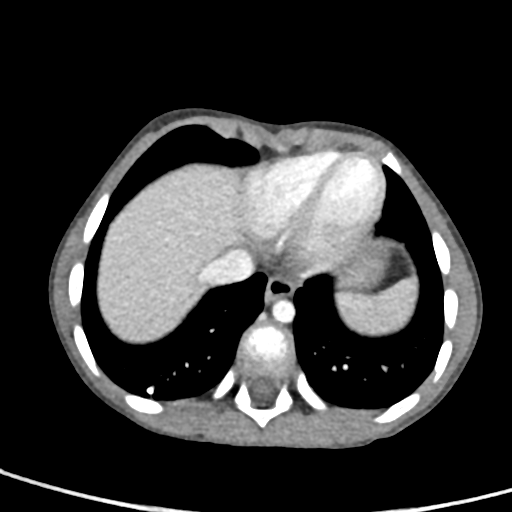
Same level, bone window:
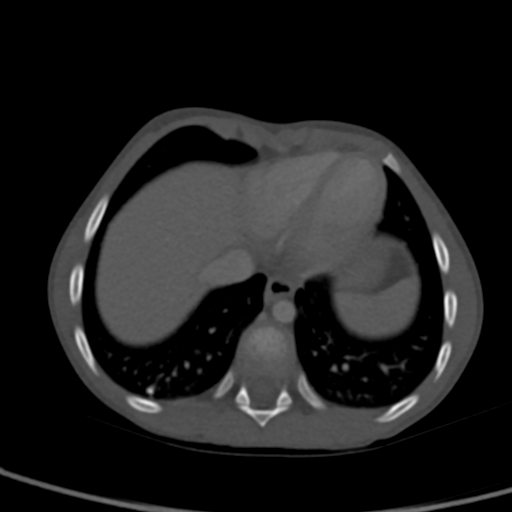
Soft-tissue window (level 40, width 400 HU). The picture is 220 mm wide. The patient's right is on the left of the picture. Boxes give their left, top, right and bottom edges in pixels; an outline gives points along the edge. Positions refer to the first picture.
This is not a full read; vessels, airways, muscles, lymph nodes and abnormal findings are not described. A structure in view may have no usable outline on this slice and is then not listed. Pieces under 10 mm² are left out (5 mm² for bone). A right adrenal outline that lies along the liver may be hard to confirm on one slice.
Axial CT, boy, 5 years old, with contrast.
Outlined structures:
| Label | Position |
|---|---|
| Spinal canal | outline (260, 377) (270, 379) (274, 383) (276, 388) (276, 394) (274, 399) (266, 405) (259, 405) (255, 403) (250, 395) (249, 390) (251, 384) |
| Right lung | outline (185, 126) (202, 126) (224, 140) (242, 142) (256, 155) (251, 160) (231, 164) (204, 159) (185, 161) (146, 181) (121, 205) (107, 222) (99, 244) (93, 281) (99, 319) (117, 342) (133, 348) (146, 348) (170, 337) (211, 291) (245, 282) (255, 274) (265, 278) (263, 306) (242, 329) (233, 358) (216, 383) (200, 393) (177, 397) (156, 397) (156, 384) (150, 383) (145, 394) (141, 395) (117, 383) (92, 352) (82, 318) (84, 273) (110, 199) (124, 177) (161, 138) |
| Left lung | outline (385, 167) (403, 181) (429, 231) (443, 290) (443, 332) (433, 367) (409, 394) (382, 407) (348, 407) (319, 395) (300, 365) (293, 331) (296, 316) (294, 295) (309, 280) (327, 281) (339, 320) (360, 337) (377, 339) (391, 336) (411, 322) (420, 296) (417, 267) (402, 241) (378, 230) (386, 199) |
| Heart | outline (322, 151) (358, 152) (372, 157) (383, 173) (383, 200) (370, 230) (348, 256) (326, 271) (298, 274) (269, 259) (244, 235) (237, 218) (240, 183) (260, 163) |
| Esophagus | outline (273, 276) (280, 276) (292, 281) (295, 284) (293, 293) (290, 295) (283, 295) (272, 301) (269, 301) (267, 298) (267, 284) (269, 279) |
| Liver | outline (191, 164) (220, 166) (237, 178) (235, 221) (241, 242) (214, 256) (200, 270) (196, 278) (207, 289) (177, 325) (153, 341) (126, 341) (109, 328) (98, 300) (99, 265) (108, 228) (144, 188) (161, 176) |
| Spleen | outline (413, 275) (417, 276) (417, 301) (409, 320) (399, 330) (386, 335) (364, 335) (351, 329) (340, 317) (335, 301) (338, 292) (374, 295) |
| Stomach | outline (376, 239) (384, 239) (392, 244) (389, 262) (379, 281) (372, 287) (366, 289) (344, 288) (338, 286) (336, 284) (336, 279) (342, 265) (357, 251) |
| Bones | left=69, top=264, right=83, bottom=305; left=74, top=326, right=98, bottom=375; left=84, top=195, right=107, bottom=242; left=126, top=396, right=161, bottom=413; left=215, top=371, right=233, bottom=397; outline (242, 385) (245, 386) (250, 399) (250, 406) (254, 409) (270, 410) (274, 408) (276, 405) (276, 400) (284, 387) (291, 399) (291, 403) (286, 410) (270, 418) (265, 425) (261, 426) (251, 416) (238, 407) (235, 398); outline (270, 326) (279, 331) (283, 335) (282, 341) (285, 343) (285, 351) (282, 356) (277, 356) (274, 358) (270, 357) (268, 359) (265, 359) (263, 355) (258, 353) (252, 354) (248, 349) (247, 345) (248, 339) (254, 330); left=298, top=374, right=324, bottom=409; left=376, top=394, right=419, bottom=422; left=382, top=153, right=400, bottom=172; left=433, top=232, right=450, bottom=273; left=434, top=341, right=451, bottom=381; left=444, top=290, right=457, bottom=327 |
| Skin surface | outline (192, 110) (221, 111) (276, 123) (332, 121) (365, 128) (392, 143) (441, 204) (473, 261) (481, 291) (482, 316) (475, 345) (459, 376) (445, 395) (417, 420) (387, 437) (350, 449) (214, 445) (161, 435) (140, 426) (101, 399) (80, 376) (60, 340) (50, 310) (49, 277) (56, 250) (79, 209) (135, 137) (164, 115) |